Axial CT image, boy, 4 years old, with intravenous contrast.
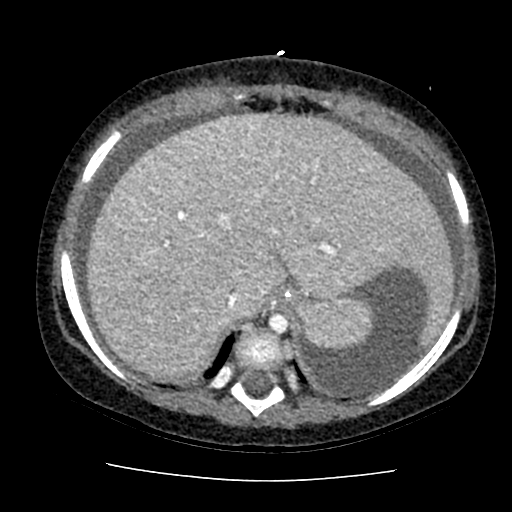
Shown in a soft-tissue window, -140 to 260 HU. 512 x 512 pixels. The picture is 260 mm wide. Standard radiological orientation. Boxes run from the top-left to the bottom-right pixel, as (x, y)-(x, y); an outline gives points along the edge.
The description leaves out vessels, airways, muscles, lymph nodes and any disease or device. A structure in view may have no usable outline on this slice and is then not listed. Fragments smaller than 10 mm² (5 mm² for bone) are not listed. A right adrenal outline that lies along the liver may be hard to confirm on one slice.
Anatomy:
| Organ or tissue | Where |
|---|---|
| Liver | outline (235, 113) (285, 113) (336, 122) (383, 154) (426, 193) (443, 224) (454, 274) (449, 313) (428, 345) (419, 346) (428, 307) (426, 286) (409, 269) (392, 266) (352, 289) (330, 296) (309, 296) (294, 280) (276, 285) (267, 294) (257, 314) (233, 321) (221, 332) (206, 366) (195, 377) (185, 381) (168, 382) (144, 376) (126, 365) (109, 348) (94, 322) (86, 288) (88, 243) (104, 199) (121, 174) (162, 140) (200, 122); 164.8 cm² |
| Right lung | (215, 339)-(231, 366) |
| Spinal canal | (249, 372)-(269, 393) |
| Esophagus | outline (282, 284) (293, 285) (301, 293) (299, 302) (294, 308) (290, 310) (280, 310) (276, 308) (271, 301) (273, 291); 1.7 cm² |
| Stomach | outline (344, 297) (359, 298) (370, 308) (373, 324) (367, 338) (358, 345) (337, 349) (325, 349) (311, 344) (305, 338) (299, 320) (298, 308) (301, 303) (305, 300) (315, 301); 8.5 cm² |
| Bones | outline (64, 253) (69, 259) (78, 300) (91, 335) (103, 354) (122, 374) (122, 377) (112, 371) (93, 350) (84, 337) (72, 314) (66, 298) (66, 293) (64, 290) (61, 275) (61, 260); outline (115, 132) (119, 133) (118, 139) (111, 147) (90, 178) (87, 181) (84, 181) (84, 171) (91, 157) (98, 148); (212, 367)-(230, 387); outline (237, 383) (241, 385) (244, 393) (251, 399) (265, 399) (276, 387) (278, 387) (282, 391) (283, 397) (279, 401) (262, 410) (257, 415) (254, 415) (232, 393) (231, 389); outline (259, 340) (267, 341) (268, 345) (274, 348) (274, 356) (272, 358) (268, 358) (263, 362) (257, 361) (250, 354) (248, 355) (245, 353) (246, 351) (251, 350) (250, 348) (255, 341) (256, 342); outline (456, 312) (458, 313) (458, 319) (453, 334) (447, 345) (430, 367) (403, 391) (385, 401) (371, 404) (370, 403) (372, 401) (391, 388) (423, 359) (439, 339); outline (448, 173) (450, 173) (456, 180) (465, 199) (468, 211) (468, 220) (466, 223) (462, 221) (459, 214) (449, 183) |
| Skin surface | outline (264, 54) (326, 62) (373, 76) (399, 88) (430, 110) (455, 140) (475, 178) (489, 220) (495, 258) (495, 299) (487, 343) (472, 376) (455, 395) (382, 429) (341, 441) (303, 447) (241, 447) (195, 441) (158, 431) (88, 401) (70, 388) (53, 366) (42, 341) (36, 308) (38, 244) (48, 199) (66, 157) (94, 118) (127, 89) (147, 78) (197, 64) |